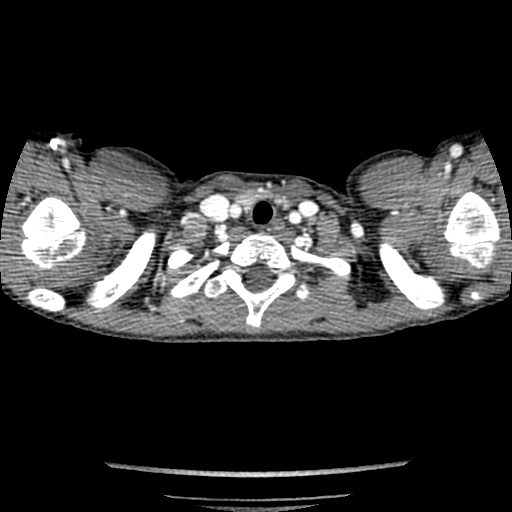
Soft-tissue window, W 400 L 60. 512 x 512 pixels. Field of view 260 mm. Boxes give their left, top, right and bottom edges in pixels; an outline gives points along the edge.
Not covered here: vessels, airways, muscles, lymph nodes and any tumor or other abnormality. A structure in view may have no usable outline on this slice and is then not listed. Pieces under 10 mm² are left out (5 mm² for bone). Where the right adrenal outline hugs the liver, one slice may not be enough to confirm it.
Pediatric CT, axial slice, 8 y, male, IV and oral contrast given.
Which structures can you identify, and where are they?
- Vertebral canal: left=244, top=265, right=273, bottom=290
- Esophagus: left=265, top=220, right=282, bottom=233
- Bone: outline (46, 198) (56, 198) (71, 210) (79, 223) (76, 231) (83, 232) (85, 239) (73, 259) (61, 260) (49, 268) (41, 268) (23, 253) (22, 243) (26, 236) (22, 226) (38, 204); left=28, top=288, right=63, bottom=310; outline (145, 234) (151, 235) (153, 238) (153, 245) (147, 263) (137, 280) (107, 306) (94, 306) (90, 299) (98, 286) (98, 283) (123, 262) (136, 241); left=168, top=249, right=190, bottom=268; outline (212, 262) (216, 262) (217, 266) (196, 291) (182, 297) (177, 297) (172, 293) (173, 289) (181, 280); outline (227, 269) (234, 270) (239, 276) (244, 288) (252, 294) (260, 294) (268, 290) (281, 274) (291, 274) (294, 278) (294, 283) (267, 306) (261, 315) (259, 325) (254, 326) (246, 322) (246, 318) (249, 313) (246, 303) (228, 285) (225, 287) (224, 291) (214, 297) (209, 297) (205, 293) (207, 282) (221, 275); left=216, top=242, right=229, bottom=254; left=231, top=234, right=289, bottom=269; outline (293, 246) (297, 247) (302, 251) (317, 256) (339, 258) (349, 266) (349, 272) (345, 276) (341, 276) (330, 267) (320, 262) (303, 261) (297, 259) (292, 255); outline (385, 244) (394, 249) (415, 274) (424, 278) (429, 277) (436, 283) (443, 295) (442, 301) (439, 305) (422, 309) (415, 305) (400, 290) (390, 277) (382, 261) (381, 251); outline (468, 192) (476, 194) (487, 204) (493, 212) (499, 229) (499, 238) (493, 243) (490, 259) (480, 267) (473, 265) (461, 256) (454, 255) (450, 250) (452, 243) (444, 234) (452, 210)
- Body surface (skin): outline (45, 131) (68, 134) (93, 148) (134, 148) (185, 177) (241, 171) (297, 175) (329, 185) (341, 183) (361, 162) (381, 152) (397, 149) (424, 152) (451, 136) (475, 134) (491, 156) (510, 209) (510, 293) (487, 307) (456, 319) (349, 340) (161, 343) (116, 338) (58, 323) (12, 300) (1, 291) (0, 281) (1, 209) (26, 144) (34, 135)